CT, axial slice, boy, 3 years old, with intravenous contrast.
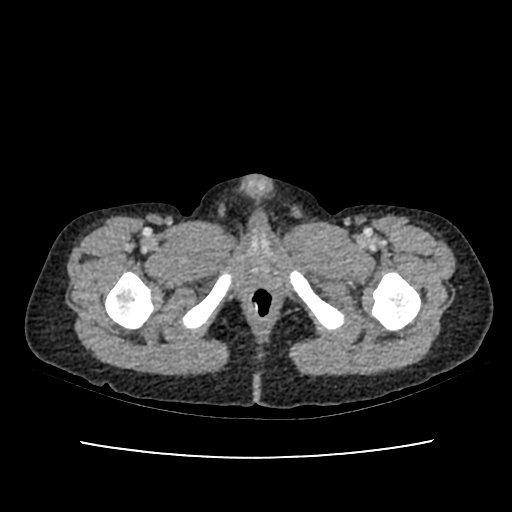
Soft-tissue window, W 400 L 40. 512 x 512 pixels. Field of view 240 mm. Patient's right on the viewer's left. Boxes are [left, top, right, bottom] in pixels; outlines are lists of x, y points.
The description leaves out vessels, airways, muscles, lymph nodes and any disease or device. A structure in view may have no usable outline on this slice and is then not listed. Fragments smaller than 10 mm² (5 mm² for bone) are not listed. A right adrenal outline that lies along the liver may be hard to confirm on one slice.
Anatomy:
Right proximal femur at outline 126,272 131,272 138,276 150,291 150,300 153,307 152,311 148,318 137,328 128,328 121,325 109,315 105,308 105,300 108,293. The rectum is at outline 255,283 272,284 276,287 280,295 280,304 277,315 271,327 265,333 257,332 251,327 242,305 241,295 243,290 247,286. Left proximal femur at outline 388,272 397,273 417,292 420,299 419,309 415,316 403,327 396,330 386,328 371,312 375,302 373,292 380,283 382,277. Other bones: outline 224,274 228,274 230,276 230,283 218,304 201,325 194,328 187,327 183,321 184,316 209,294 216,282; outline 294,271 298,272 306,280 311,290 321,300 335,308 342,314 343,322 339,326 333,329 328,329 318,320 308,305 295,290 290,280 290,275. The outer skin contour is at outline 246,175 282,180 304,190 331,209 372,204 400,206 430,212 451,223 476,255 491,292 491,319 476,351 466,361 441,375 382,397 344,405 285,410 168,403 131,397 62,371 35,354 25,331 28,303 50,249 71,222 89,212 126,204 160,203 187,209 218,184.